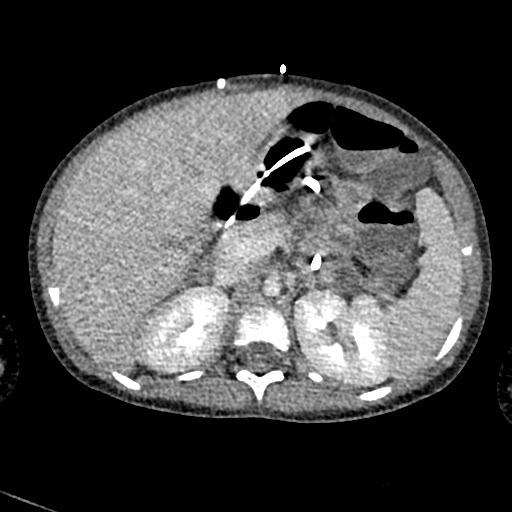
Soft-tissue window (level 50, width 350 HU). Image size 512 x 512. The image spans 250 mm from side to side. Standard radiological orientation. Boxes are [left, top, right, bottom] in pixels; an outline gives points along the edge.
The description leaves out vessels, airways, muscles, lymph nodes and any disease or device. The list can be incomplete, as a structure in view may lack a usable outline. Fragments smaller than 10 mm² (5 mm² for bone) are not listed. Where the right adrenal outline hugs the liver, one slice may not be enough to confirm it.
Transverse CT slice, 3-year-old male, contrast given.
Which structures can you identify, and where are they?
Spinal canal: [243, 342, 276, 373]
Liver: outline 260,90 283,90 309,96 278,120 235,178 222,181 212,192 198,231 199,245 195,257 179,283 145,315 135,331 133,367 122,370 99,359 74,334 64,310 55,271 56,220 70,182 97,147 138,120 209,98
Spleen: outline 425,187 440,196 451,218 460,257 460,291 447,329 433,352 412,372 393,378 390,374 387,310 408,293 424,265 425,250 416,198 418,191
Stomach: outline 282,133 301,134 318,140 325,148 325,157 304,170 287,195 276,201 262,203 239,186 238,177 266,145
Pancreas: outline 268,213 275,214 280,217 289,228 289,232 286,235 274,235 271,238 274,247 271,251 261,253 248,249 239,245 230,236 230,231 233,228 254,223; [367, 278, 386, 289]
Duodenum: outline 225,182 236,186 258,203 262,207 262,212 257,219 236,224 220,239 214,240 210,235 207,212 216,190
Small intestine: outline 315,169 356,180 368,191 352,215 355,242 352,259 363,278 361,289 354,293 309,283 300,273 296,253 290,245 298,183 306,172
Large intestine: outline 317,99 337,102 395,125 413,139 427,159 429,172 425,180 420,185 396,192 390,199 409,207 416,218 412,272 398,285 391,284 368,268 360,254 354,215 370,195 365,182 342,166 329,136 297,131 285,122 294,108
Right kidney: outline 200,287 220,290 227,298 225,326 214,349 198,364 180,371 158,371 143,365 136,357 135,344 144,321 166,301
Left kidney: outline 318,291 332,292 348,306 360,295 369,296 379,303 385,315 389,342 389,368 382,381 372,385 348,383 322,373 308,360 296,333 294,306 304,295
Skeleton: [49, 288, 59, 303]; [115, 373, 138, 389]; [182, 372, 199, 379]; [237, 311, 287, 349]; outline 242,370 246,370 258,377 261,377 269,372 278,371 281,373 282,378 277,381 270,382 265,387 262,394 259,397 249,384 238,378 237,374; [310, 373, 320, 380]; [362, 388, 388, 399]; [440, 321, 460, 355]; [463, 248, 470, 253]
Outer skin contour: [1, 317, 19, 397]; outline 252,72 277,75 294,72 372,92 424,124 447,145 467,171 479,197 487,227 491,291 483,327 467,362 436,393 388,413 335,423 193,417 140,407 101,393 79,381 50,348 32,299 28,238 38,199 58,163 95,126 145,96 173,86; outline 510,354 510,359 505,365 501,376 501,399 506,410 510,414 510,418 504,414 498,401 498,374 502,363